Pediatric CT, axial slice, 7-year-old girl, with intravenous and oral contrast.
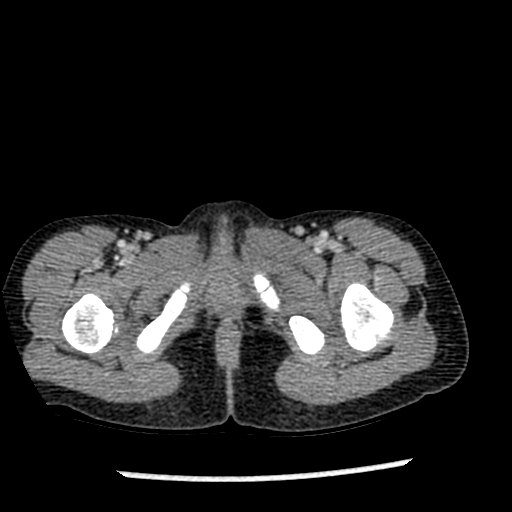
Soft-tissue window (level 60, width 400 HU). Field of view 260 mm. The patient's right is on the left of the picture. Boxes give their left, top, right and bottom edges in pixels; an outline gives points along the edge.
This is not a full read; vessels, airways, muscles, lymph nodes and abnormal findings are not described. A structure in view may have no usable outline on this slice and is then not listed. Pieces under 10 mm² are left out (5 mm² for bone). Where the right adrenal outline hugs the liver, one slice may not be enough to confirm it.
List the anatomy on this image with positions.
- Right proximal femur: outline (86, 295) (96, 296) (102, 301) (111, 312) (115, 327) (107, 343) (91, 353) (80, 351) (72, 346) (64, 336) (62, 329) (62, 322) (67, 311)
- Left proximal femur: outline (352, 283) (365, 286) (389, 308) (393, 316) (393, 326) (389, 337) (381, 345) (364, 351) (355, 349) (348, 343) (340, 314) (344, 293)
- Other bones: outline (185, 283) (188, 284) (189, 289) (187, 292) (184, 293) (186, 296) (184, 307) (169, 325) (159, 344) (150, 352) (142, 351) (137, 346) (138, 336) (150, 323) (162, 313) (174, 292); outline (257, 274) (262, 275) (268, 281) (269, 285) (273, 289) (278, 299) (276, 308) (271, 308) (262, 300) (260, 293) (254, 284) (254, 277); outline (296, 315) (302, 316) (309, 320) (323, 334) (323, 345) (319, 350) (313, 354) (306, 353) (300, 349) (294, 337) (289, 325) (289, 320) (292, 316)
- Outer skin contour: outline (224, 200) (247, 202) (274, 216) (316, 210) (377, 212) (399, 218) (415, 228) (438, 257) (464, 317) (468, 357) (459, 379) (442, 391) (386, 415) (344, 427) (304, 433) (276, 432) (235, 424) (184, 431) (141, 429) (93, 419) (47, 400) (26, 368) (1, 298) (2, 282) (23, 243) (41, 227) (63, 218) (128, 214) (172, 222) (202, 204)